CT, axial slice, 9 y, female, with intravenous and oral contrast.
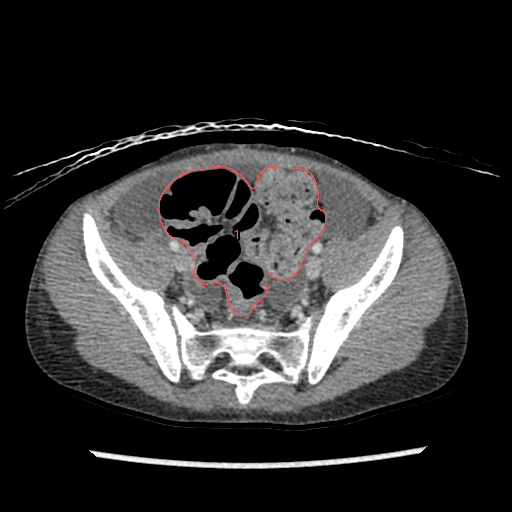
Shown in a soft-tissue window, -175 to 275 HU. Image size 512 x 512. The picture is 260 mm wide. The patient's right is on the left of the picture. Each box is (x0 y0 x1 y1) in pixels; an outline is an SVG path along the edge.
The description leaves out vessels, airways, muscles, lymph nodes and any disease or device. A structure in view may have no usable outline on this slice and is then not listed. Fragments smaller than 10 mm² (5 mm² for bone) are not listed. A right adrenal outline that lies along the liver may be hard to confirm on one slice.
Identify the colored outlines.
1: large intestine
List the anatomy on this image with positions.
The large intestine is at outline M210 166L231 168L252 188L260 172L268 166L307 170L317 186V205L325 212L323 229L308 246L297 272L286 279L266 273L265 295L249 313L241 316L230 309L225 289L220 283L202 284L195 278L193 255L183 242L168 235L159 218V199L167 186L183 172Z. The skeleton is at outline M85 214L93 218L100 239L121 272L135 286L154 291L163 300V308L169 316L176 336L177 354L181 365L177 381L171 380L163 372L128 311L93 273L84 244Z; outline M173 307L199 332L251 328L290 333L297 331L306 319L310 318L305 365L299 371L296 381L292 382L293 377L284 372L271 353L262 351L254 362L237 364L228 351H220L205 366L201 377L194 378L182 360V337L174 319Z; outline M264 368L278 374L286 381H271L260 384L253 391L249 400L246 403H241L239 401L236 394L237 385L235 383H230L223 379H217L212 375L218 370H225L237 376L248 377L262 372Z; outline M396 226H399L403 233V244L400 262L393 279L350 330L320 379L311 383L308 364L316 329L326 305L339 290L357 283L366 274Z. The outer skin contour is at outline M204 140H253L306 147L349 166L422 212L451 254L465 299L467 342L453 376L438 389L421 397L342 420L306 425L161 419L95 399L50 378L35 361L25 330L30 279L50 230L63 212L85 194L175 148Z.